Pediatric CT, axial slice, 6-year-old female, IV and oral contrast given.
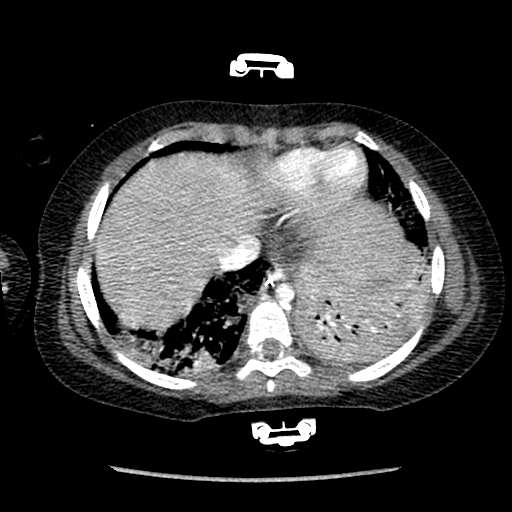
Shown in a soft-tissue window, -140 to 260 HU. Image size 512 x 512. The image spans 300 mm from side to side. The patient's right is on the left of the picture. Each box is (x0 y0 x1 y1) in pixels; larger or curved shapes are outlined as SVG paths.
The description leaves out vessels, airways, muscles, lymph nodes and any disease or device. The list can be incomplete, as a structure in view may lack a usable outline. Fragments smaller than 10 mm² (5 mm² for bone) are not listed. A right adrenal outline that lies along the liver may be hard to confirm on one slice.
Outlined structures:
Spinal canal at (261 339 280 357). The right lung is at outline M96 291L100 293L104 301L116 317L115 326L111 331L108 330L105 326L100 315L96 300Z; outline M183 141L215 143L220 144L225 149L220 152H214L205 151L201 149L187 148L163 155L157 154V152L163 148L176 142Z; outline M216 280L229 288L237 308L235 314L225 319L226 326H235L240 329L237 345L231 355L224 361H220L214 353L207 349L203 347L194 349L189 344L176 349L168 356L164 355V336L167 330L186 318L200 301L206 286Z. Left lung at (366 151 409 206). Heart: outline M333 142H350L362 150L367 162V175L362 188L348 204L333 213L318 217H299L290 213L270 193L267 184L269 163L289 148Z. Esophagus at (261 271 283 291). The liver is at outline M190 152L228 155L251 167L259 175L261 184V219L255 231L223 262L178 320L158 329L136 327L124 321L102 293L95 261L100 227L115 194L136 171L160 158Z; outline M365 198L380 205L399 224L405 241V255L401 266L347 287L337 283L323 267L308 236V228L316 221L342 213Z. Bones at outline M80 269H83L84 271L87 270L86 273L89 279L97 307V325H95L88 317L79 296L77 283L75 279Z; outline M105 185H107V197L97 227L93 236L90 238L88 236L87 230L89 212L96 196L101 188Z; outline M119 354H123L134 363L148 370L155 371L167 376L188 380L192 382L194 385L191 387L173 389L155 384L144 379L121 362L118 359Z; (149 142 162 149); outline M289 356H292L300 362L306 364L309 367V372L306 375L301 376L293 370L285 367L276 374L271 376L265 374L258 369H253L242 379L239 378L237 375L240 370L251 359L259 360L261 362H272Z; (247 302 291 347); outline M418 329H420L419 336L413 348L400 362L391 369L373 379L363 381H354L350 379L351 375L373 365L395 352L405 343L412 339Z; (355 132 377 149); outline M411 182L417 185L427 200L429 206L428 217H425L421 213L414 201L410 190Z; (431 248 444 293). Skin surface at (1 233 30 322); outline M180 100L354 104L398 118L433 141L455 164L475 193L495 234L503 263V314L492 341L477 362L441 391L396 409L286 407L268 413L253 410L244 415L232 413L191 422L171 421L104 405L62 384L44 363L33 331L39 280L36 251L44 208L65 170L101 132L134 112Z.